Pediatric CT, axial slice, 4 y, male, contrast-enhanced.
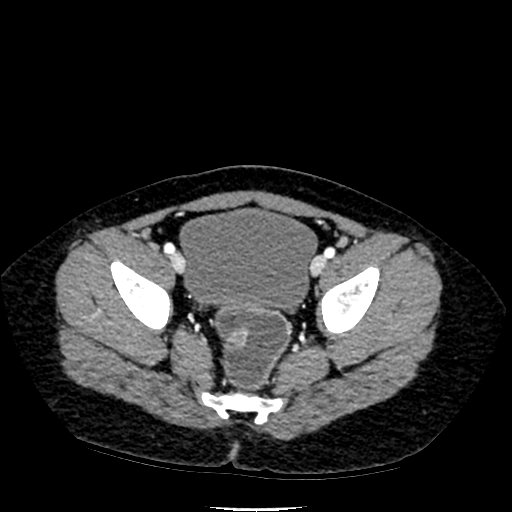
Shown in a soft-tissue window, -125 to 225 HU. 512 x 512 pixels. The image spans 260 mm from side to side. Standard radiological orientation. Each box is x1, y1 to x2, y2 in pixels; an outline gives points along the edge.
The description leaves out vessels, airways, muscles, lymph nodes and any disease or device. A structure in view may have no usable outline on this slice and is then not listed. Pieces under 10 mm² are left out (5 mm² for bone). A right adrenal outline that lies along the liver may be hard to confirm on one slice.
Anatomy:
Urinary bladder: outline [237, 209, 273, 212, 302, 223, 314, 234, 315, 249, 307, 264, 307, 292, 294, 306, 205, 302, 189, 291, 186, 285, 188, 265, 180, 245, 181, 229, 196, 218]; 28.8 cm². Rectum at outline [228, 304, 275, 310, 289, 325, 287, 344, 265, 380, 254, 389, 237, 386, 226, 375, 223, 343, 215, 321, 218, 312]; 12.1 cm². Bones at outline [115, 261, 122, 263, 165, 291, 169, 298, 170, 308, 167, 321, 162, 327, 156, 329, 146, 325, 126, 305, 112, 277, 111, 265]; outline [204, 392, 217, 398, 225, 395, 232, 396, 240, 394, 247, 397, 257, 397, 263, 400, 280, 399, 282, 403, 276, 411, 270, 411, 267, 414, 265, 421, 261, 423, 256, 423, 255, 420, 258, 412, 254, 410, 244, 411, 227, 408, 225, 410, 227, 417, 221, 417, 214, 408, 206, 405, 203, 402, 201, 396]; x1=321 y1=267 x2=379 y2=333. Skin surface at outline [241, 164, 307, 172, 376, 198, 440, 236, 470, 260, 494, 287, 502, 303, 503, 315, 489, 358, 453, 417, 415, 453, 379, 467, 316, 475, 163, 463, 119, 453, 81, 439, 65, 425, 38, 389, 22, 358, 1, 299, 1, 272, 48, 234, 97, 204, 173, 176].